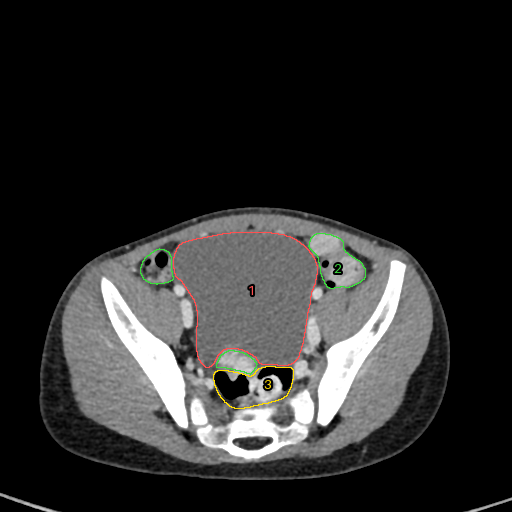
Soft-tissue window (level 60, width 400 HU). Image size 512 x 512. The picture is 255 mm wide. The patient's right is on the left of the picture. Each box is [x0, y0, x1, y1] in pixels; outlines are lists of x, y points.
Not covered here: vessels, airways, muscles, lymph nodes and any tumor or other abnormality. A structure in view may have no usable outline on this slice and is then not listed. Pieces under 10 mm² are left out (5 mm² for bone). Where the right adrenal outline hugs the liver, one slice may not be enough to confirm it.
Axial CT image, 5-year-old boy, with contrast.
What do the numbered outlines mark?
1: urinary bladder
2: large intestine
3: rectum
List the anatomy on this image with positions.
Large intestine: [140, 248, 173, 284]; [216, 350, 257, 374]; [308, 233, 365, 288]; 9.1 cm². Urinary bladder at outline 230,232 284,234 303,244 315,259 317,274 303,343 298,358 291,364 261,364 254,356 237,348 224,349 209,367 198,359 196,306 175,276 174,253 182,242; 37.7 cm². Rectum: outline 265,366 291,367 293,369 291,387 283,398 250,407 234,408 224,402 218,394 213,380 215,371 228,370 250,376 258,368; 6.5 cm². Bones: outline 103,278 113,284 137,320 171,350 184,382 186,427 180,426 173,418 152,382 114,329 101,290; [191, 399, 207, 425]; outline 305,390 309,393 313,403 313,416 304,425 307,430 305,436 294,443 283,445 260,457 247,459 232,455 221,447 207,445 200,440 197,432 199,428 231,423 234,421 235,413 244,408 250,410 270,408 272,412 267,420 279,428 287,428 296,421 294,408 290,402 with a hole 254,436 270,437 272,441 256,450 246,450 232,441 237,437; outline 393,260 405,265 395,313 387,329 357,371 341,405 323,425 317,421 318,387 328,364 327,351 334,344 356,334 371,317 385,290 390,263. Skin surface at outline 243,206 283,207 326,216 385,238 404,248 418,261 439,296 449,331 447,386 430,425 410,446 385,461 358,471 316,479 233,481 144,476 94,465 66,451 51,437 43,423 38,391 44,338 52,312 69,281 86,263 107,250 201,214.